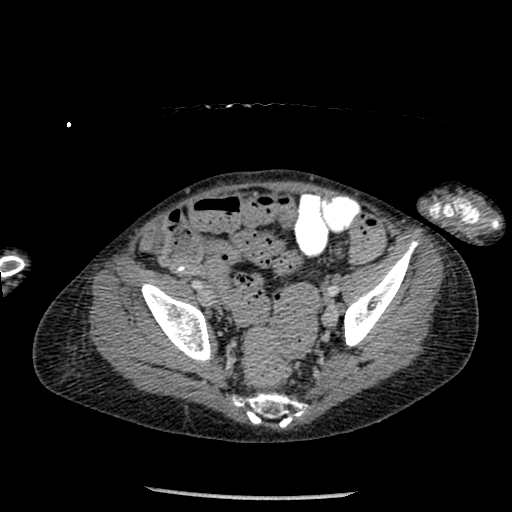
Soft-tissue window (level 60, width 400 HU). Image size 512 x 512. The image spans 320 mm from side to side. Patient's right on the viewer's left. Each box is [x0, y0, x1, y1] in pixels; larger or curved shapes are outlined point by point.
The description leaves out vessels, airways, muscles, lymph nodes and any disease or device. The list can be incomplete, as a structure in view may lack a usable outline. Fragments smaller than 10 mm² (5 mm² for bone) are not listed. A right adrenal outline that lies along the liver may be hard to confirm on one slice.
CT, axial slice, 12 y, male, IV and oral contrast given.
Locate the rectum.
Outline 252,326 269,328 284,338 296,338 312,333 316,335 315,344 311,351 299,359 293,359 290,362 291,374 280,385 272,389 253,388 245,380 244,335 246,330.
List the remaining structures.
- Small intestine: [138, 217, 164, 254]; outline 307,192 320,195 346,196 360,205 360,208 344,229 331,232 322,251 315,257 307,255 292,244 294,228 299,217 300,196
- Large intestine: outline 232,194 244,197 289,194 293,197 297,218 290,230 276,223 260,229 283,238 288,243 288,250 295,249 302,254 303,263 295,274 283,279 274,275 270,268 246,260 237,262 233,267 262,276 268,297 292,282 312,282 323,301 316,331 287,336 264,324 240,327 233,322 228,305 212,282 196,275 176,275 158,263 167,243 164,219 169,210 200,198; [332, 211, 387, 263]
- Bones: [0, 256, 24, 276]; outline 145,284 155,286 171,298 192,305 201,312 206,323 210,345 210,355 207,359 198,360 189,356 168,337 145,300 142,292 142,287; outline 260,394 278,395 298,403 303,403 306,407 303,413 296,416 283,427 280,425 282,420 279,417 264,417 256,411 253,413 260,421 258,423 254,423 247,414 249,411 247,407 243,405 236,405 233,402 232,398 237,396 251,399 256,398; outline 412,242 417,243 410,254 400,286 391,301 365,336 356,344 348,345 345,340 344,329 344,318 347,309 371,291 384,278 407,252; [430, 204, 439, 218]; [444, 205, 453, 216]; outline 456,199 463,199 467,201 471,207 476,210 478,214 478,218 476,221 470,222 463,219 465,216 460,211 456,211 454,209 452,202; [492, 222, 499, 230]
- Skin surface: [0, 247, 29, 288]; outline 267,169 298,170 329,178 403,211 412,210 424,191 443,182 465,184 487,196 498,207 505,222 501,236 492,243 466,244 460,248 475,287 479,324 471,354 455,376 415,403 372,425 320,439 286,443 233,443 143,427 61,397 40,381 32,360 38,324 55,298 108,244 147,211 191,184 228,172